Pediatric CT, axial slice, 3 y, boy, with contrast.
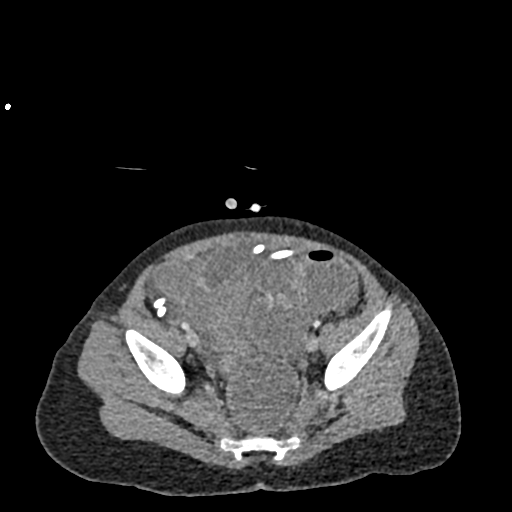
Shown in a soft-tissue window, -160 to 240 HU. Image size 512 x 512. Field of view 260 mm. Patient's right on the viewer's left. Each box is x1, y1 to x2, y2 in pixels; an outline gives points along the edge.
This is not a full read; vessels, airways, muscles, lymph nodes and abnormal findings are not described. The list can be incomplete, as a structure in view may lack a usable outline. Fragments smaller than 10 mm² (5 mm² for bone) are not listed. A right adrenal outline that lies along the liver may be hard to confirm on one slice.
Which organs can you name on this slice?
Small intestine, large intestine and rectum.
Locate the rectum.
Outline [257, 356, 270, 356, 287, 362, 296, 370, 300, 381, 297, 401, 289, 418, 280, 429, 269, 434, 250, 434, 239, 429, 230, 418, 225, 404, 226, 382, 242, 364].
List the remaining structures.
- Small intestine: outline [254, 235, 287, 236, 335, 252, 353, 266, 358, 274, 359, 288, 343, 302, 329, 307, 301, 306, 275, 299, 254, 301, 246, 317, 246, 344, 222, 353, 217, 358, 216, 368, 212, 369, 200, 359, 196, 351, 198, 334, 187, 321, 173, 323, 157, 316, 150, 300, 150, 275, 159, 264, 219, 238]
- Large intestine: outline [356, 293, 358, 293, 357, 301, 349, 312, 322, 313, 309, 322, 305, 356, 300, 365, 294, 365, 272, 354, 259, 353, 242, 362, 226, 377, 220, 376, 219, 358, 224, 354, 242, 350, 248, 344, 247, 320, 256, 302, 277, 301, 319, 310, 340, 306]
- Bones: outline [128, 330, 134, 330, 141, 334, 167, 352, 178, 363, 183, 372, 185, 381, 181, 391, 178, 393, 168, 392, 159, 388, 148, 379, 129, 348, 126, 340, 126, 332]; outline [254, 438, 270, 438, 277, 442, 280, 442, 277, 444, 280, 448, 286, 447, 288, 449, 281, 459, 275, 459, 277, 453, 274, 450, 263, 448, 243, 450, 240, 453, 241, 457, 237, 459, 234, 452, 231, 449, 224, 449, 221, 446, 223, 439, 231, 440, 238, 443, 243, 440]; outline [387, 309, 390, 313, 389, 319, 382, 338, 374, 352, 348, 382, 335, 389, 329, 389, 324, 379, 326, 369, 331, 359, 359, 335, 380, 312]
- Skin surface: outline [250, 211, 296, 218, 345, 238, 373, 257, 414, 294, 441, 334, 455, 372, 461, 422, 451, 454, 439, 465, 416, 473, 370, 475, 338, 485, 293, 491, 202, 496, 164, 495, 92, 481, 62, 467, 47, 453, 38, 437, 36, 409, 54, 358, 73, 328, 116, 275, 162, 236, 191, 223]